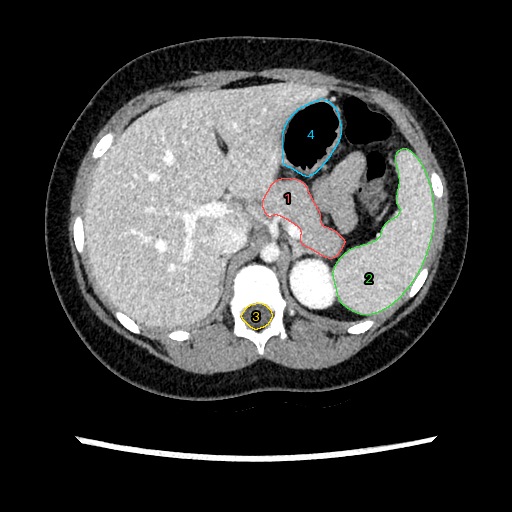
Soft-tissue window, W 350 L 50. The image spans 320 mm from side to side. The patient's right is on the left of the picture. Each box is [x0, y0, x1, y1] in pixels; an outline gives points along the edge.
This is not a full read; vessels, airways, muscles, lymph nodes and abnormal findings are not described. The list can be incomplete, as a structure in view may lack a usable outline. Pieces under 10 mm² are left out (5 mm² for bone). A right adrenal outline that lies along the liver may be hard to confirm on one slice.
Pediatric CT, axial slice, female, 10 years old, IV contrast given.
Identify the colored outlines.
1: pancreas
2: spleen
3: spinal canal
4: stomach
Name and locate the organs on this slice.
Spinal canal at [241, 303, 272, 329]. The liver is at outline 280,82 320,86 328,93 300,105 284,122 279,168 261,198 244,198 242,201 251,215 250,228 246,232 233,225 221,225 216,229 214,240 221,260 215,307 203,319 181,327 155,329 135,321 104,294 86,255 84,202 99,160 131,123 171,98 193,92. The spleen is at outline 402,148 410,150 418,158 429,180 434,208 431,239 421,268 402,295 381,311 360,314 340,302 332,272 345,252 375,240 384,224 398,214 400,209 396,195 399,178 395,155. Stomach at outline 319,99 329,101 336,108 341,134 338,143 323,165 315,173 305,176 283,164 282,133 287,120 297,109. Pancreas at outline 281,178 297,179 303,182 319,210 321,223 336,231 344,239 345,242 336,256 328,258 303,245 300,241 300,229 296,225 279,215 266,215 262,207 262,200 270,185. Small intestine: outline 355,151 361,152 365,157 365,166 357,181 353,195 357,222 350,232 343,234 335,226 329,215 322,211 316,203 312,195 312,182 319,177 326,176 346,156. Large intestine at outline 347,94 362,98 376,110 384,112 394,126 392,136 383,149 388,164 387,195 376,215 368,213 356,194 358,182 366,168 367,157 361,147 348,143 344,137 340,103. The right adrenal gland is at [220, 258, 227, 291]. Left adrenal gland: [291, 248, 315, 260]. Left kidney: [289, 257, 335, 309]. Bones: [73, 217, 83, 251]; outline 108,134 110,134 112,137 110,145 102,155 94,157 94,148 98,142; [116, 312, 138, 332]; [169, 330, 188, 340]; outline 255,265 263,266 274,273 278,283 279,294 285,302 281,318 285,337 282,338 280,333 270,336 263,346 262,353 258,351 257,346 251,340 236,335 234,332 235,318 232,313 231,303 234,297 236,276 244,268 with a hole 257,301 267,304 275,311 269,327 261,333 247,329 239,317 240,311 244,307; [348, 320, 372, 333]; [409, 269, 427, 296]; [431, 174, 442, 196]. Skin surface at outline 221,36 313,38 367,50 388,61 409,79 443,120 459,149 467,180 469,226 457,280 433,321 401,356 381,371 351,385 326,391 266,391 213,401 187,401 157,395 116,375 87,347 68,319 54,288 46,255 44,215 50,177 68,132 101,86 130,61 165,46.